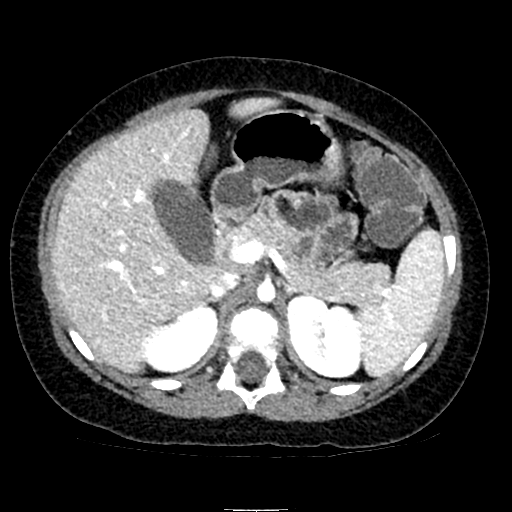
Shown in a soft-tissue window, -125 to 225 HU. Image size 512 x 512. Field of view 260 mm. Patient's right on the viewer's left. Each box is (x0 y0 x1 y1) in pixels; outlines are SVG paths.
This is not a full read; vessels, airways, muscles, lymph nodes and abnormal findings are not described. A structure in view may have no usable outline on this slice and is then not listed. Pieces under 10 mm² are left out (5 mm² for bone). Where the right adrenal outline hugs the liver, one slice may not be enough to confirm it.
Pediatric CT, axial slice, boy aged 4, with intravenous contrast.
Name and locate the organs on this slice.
Spinal canal: (238 354 265 381)
Liver: outline M185 110H199L207 116V140L215 144L216 158L197 186L168 173L152 179L147 189V200L154 221L172 251L192 269L203 271L218 263L230 262L245 264L252 270L217 274L208 295L196 306L153 328L140 346L145 369L133 373L102 357L70 320L54 282L52 241L66 191L77 171L93 154L156 118Z; (229 97 281 118)
Gallbladder: outline M167 175L176 176L186 182L199 195L211 214L215 261L210 267L200 269L186 262L169 243L158 225L150 205L149 189L156 178Z
Spleen: outline M426 228L437 232L443 255V282L433 317L418 342L397 365L385 373L370 375L362 362L357 312L386 297L394 284L402 254Z
Stomach: outline M279 110L303 112L329 128L344 157L341 183L295 180L273 188L262 187L259 200L250 211L233 214L218 210L212 203L210 192L217 175L236 164L232 154L235 132L255 116Z
Pancreas: outline M254 216H256L265 226L274 240L275 244L271 247H266L259 239H251L233 246L231 244L232 238L245 227L248 219Z; outline M351 262L384 264L389 268L390 281L381 292L379 300L355 305L337 301L333 295L321 298L299 289L289 281L286 275V266L289 263L310 269L326 270Z
Duodenum: outline M215 211L223 214L245 217V224L230 238L219 259L216 256L217 236L216 225L213 215Z
Small intestine: outline M282 189L305 191L312 195L333 194L343 210L357 216L355 245L358 257L331 268H315L284 261L272 233L257 212L264 195Z
Large intestine: outline M351 137L365 139L395 156L426 196L421 225L407 240L395 247L377 245L364 227L369 210L360 201L354 185L353 163L345 146Z
Right adrenal gland: (201 297 218 304)
Left adrenal gland: (283 284 298 298)
Right kidney: outline M203 306L209 307L214 312L217 325L213 340L202 356L192 365L177 371H163L153 367L146 360L142 350L147 337L157 328L172 323L182 314Z
Left kidney: outline M298 296L317 298L328 308L341 306L351 312L357 325L359 342V363L352 373L341 377L325 376L311 369L298 356L292 344L287 318L288 304Z
Bones: (71 332 92 358); (153 380 179 389); outline M251 308L265 312L277 324V333L271 346L275 351L273 365L283 388L280 391L264 395L250 408L234 391L222 389L218 386V383L224 369L229 365L233 370L235 384L238 387L253 391L265 384L272 366L260 351L253 346H248L235 359L229 353L230 347L235 342V336L230 329L232 321L237 314Z; (332 384 357 395); (404 344 425 368); (444 236 455 271)
Skin surface: outline M216 56H254L306 62L352 76L389 93L431 128L471 192L483 225L489 258L487 315L479 348L465 380L446 408L426 427L398 443L379 449L349 450L335 447L174 446L135 442L94 427L66 412L43 388L28 361L12 305L10 239L16 210L32 176L68 129L120 86L167 66Z